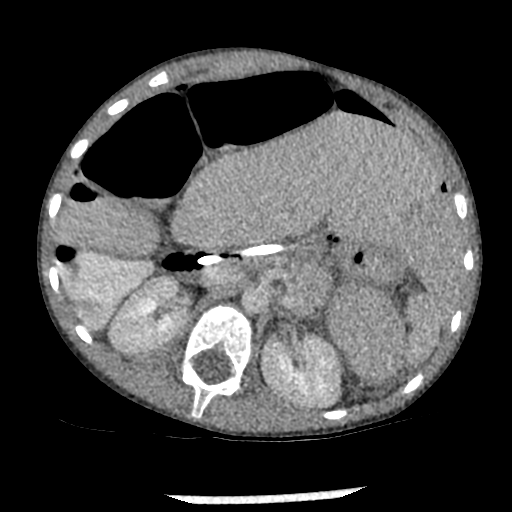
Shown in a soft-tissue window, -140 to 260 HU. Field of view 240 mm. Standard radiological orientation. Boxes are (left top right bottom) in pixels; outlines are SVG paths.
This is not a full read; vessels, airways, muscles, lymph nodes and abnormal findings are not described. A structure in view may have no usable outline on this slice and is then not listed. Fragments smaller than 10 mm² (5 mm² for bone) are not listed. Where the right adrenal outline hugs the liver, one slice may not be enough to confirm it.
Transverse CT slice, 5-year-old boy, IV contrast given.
Anatomy:
Vertebral canal: outline M205 350H216L222 352L228 358L230 363L229 373L221 381H204L197 374L194 363L198 354Z
Liver: outline M335 113L360 116L388 126L413 141L429 160L439 191L453 215L461 256L459 294L442 325L432 293L402 259L387 250L335 231L330 227L326 214L302 234L275 241L204 246L183 243L172 237L170 228L174 212L189 183L201 169L228 154L269 142Z
Spleen: outline M415 291L426 292L433 298L438 314V336L431 353L424 360L416 364L407 365L404 363V351L410 327L406 314V306L409 295Z
Stomach: outline M305 238L319 239L322 243V250L319 253L315 254H300L279 252L273 249V246L275 244Z; outline M353 243L372 246L399 259L404 265L403 277L395 283L379 284L346 273L340 266V257L343 249L347 245Z
Pancreas: outline M296 261L314 262L323 267L329 274V294L320 311L319 323L297 313L293 308L294 300L288 291L287 278L291 264Z
Duodenum: outline M252 245H269L271 251L256 257L212 265L191 276L165 271L158 264L160 255L167 250Z
Small bowel: (400 271 421 293)
Large bowel: outline M286 67L310 68L321 73L333 89L332 107L320 117L281 135L253 145L210 153L176 198L156 214L159 242L152 257L151 272L117 306L100 331L87 328L68 300L53 255L56 227L66 190L87 149L122 113L158 90L186 82Z; outline M348 281L360 282L382 291L403 326L399 367L391 377L379 383L366 381L350 369L327 327L326 308L330 297L340 284Z
Right kidney: outline M164 275L177 279L179 292L185 290L193 294L191 306L182 326L168 341L149 351L128 352L113 347L108 339V330L116 313L144 282Z
Left kidney: outline M271 334H275L285 344L292 364L301 371L305 370V366L299 346L304 335H318L331 346L338 361L340 375L339 397L333 405L329 407L299 405L283 398L270 387L262 373L261 354L264 343Z
Bone: (49 195 60 215); (49 268 57 288); (72 140 87 157); (76 326 90 341); (109 100 126 114); (150 73 167 85); outline M218 306H227L236 310L248 322L249 356L236 390L229 395L216 394L200 415L195 417L192 413L195 390L183 379L186 349L190 336L202 316Z with a hole M213 345L227 353L235 373L219 384L208 385L195 373L189 359L200 350Z; (326 410 344 419); (405 376 421 391); (452 313 460 329); (454 195 465 216); (464 253 473 268)
Body surface (skin): outline M226 47L274 50L382 84L422 109L445 133L461 161L475 202L481 236L482 267L477 302L463 341L446 369L416 401L390 418L349 431L300 438L240 437L208 431L148 409L110 388L74 355L50 317L38 277V222L46 189L62 155L94 112L142 73L183 54Z